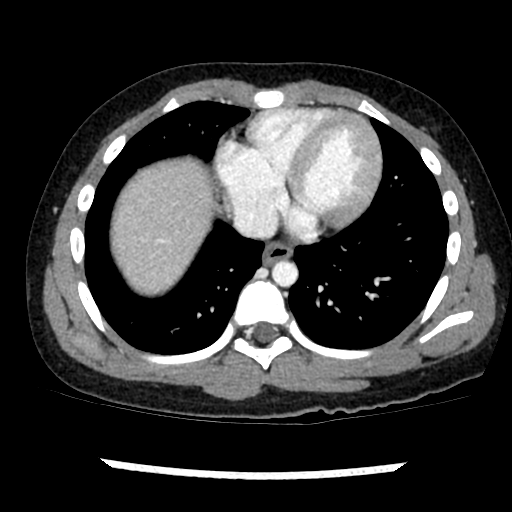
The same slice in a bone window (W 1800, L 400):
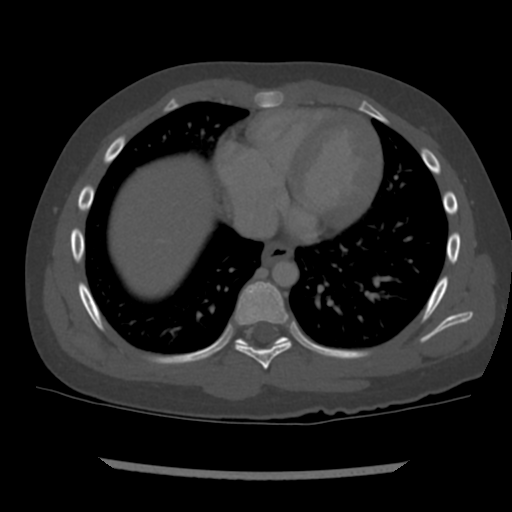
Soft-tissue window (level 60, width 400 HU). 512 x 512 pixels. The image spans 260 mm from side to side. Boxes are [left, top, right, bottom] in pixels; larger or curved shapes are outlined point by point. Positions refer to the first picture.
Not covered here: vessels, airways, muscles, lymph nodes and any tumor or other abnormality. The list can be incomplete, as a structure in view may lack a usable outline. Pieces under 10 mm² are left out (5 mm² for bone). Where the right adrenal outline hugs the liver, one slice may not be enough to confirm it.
Pediatric CT, axial slice, 10-year-old girl, IV contrast given.
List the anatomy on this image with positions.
| Label | Position |
|---|---|
| Vertebral canal | [253, 322, 274, 343] |
| Right lung | outline 193,102 217,102 244,108 248,113 222,132 207,158 195,151 165,155 136,167 126,177 115,194 107,218 107,252 115,272 130,294 152,302 174,293 219,222 243,238 261,242 263,248 259,266 242,285 223,330 213,342 183,353 147,351 128,342 108,322 90,290 86,276 86,219 100,181 130,140 155,120 |
| Left lung | outline 373,120 402,136 431,173 447,219 445,258 424,305 398,333 370,347 332,347 308,335 290,308 290,289 300,277 294,252 299,246 311,246 333,238 357,221 372,204 384,172 382,144 with a hole 375,275 393,278 389,282 381,282 376,288 371,281 with a hole 324,281 328,285 320,295 320,307 317,308 314,303 316,288 with a hole 366,289 377,291 380,297 370,301 363,294 with a hole 329,296 341,310 340,314 325,303 |
| Heart | outline 278,107 352,110 367,120 379,142 382,167 370,202 355,219 314,242 296,244 284,228 278,229 268,239 243,235 226,215 216,183 214,161 220,137 255,113 |
| Esophagus | outline 274,241 279,241 286,244 290,249 290,256 286,259 278,260 271,266 265,266 262,263 264,250 270,243 |
| Liver | outline 182,159 199,162 207,173 213,198 211,218 178,276 164,289 146,293 131,283 118,262 112,244 114,214 124,190 140,172 162,162 |
| Bone | outline 74,228 78,228 80,230 83,235 84,242 83,254 80,261 78,262 73,258 69,244 70,233; [77, 185, 94, 211]; outline 80,282 82,282 86,286 97,307 102,321 103,330 100,329 94,323 79,298 77,287; [103, 135, 125, 163]; outline 229,324 231,324 233,330 227,343 220,349 205,358 177,364 162,364 148,359 149,357 167,357 190,354 207,348 221,337; [164, 98, 178, 111]; outline 257,281 269,282 278,290 283,301 283,308 288,315 285,322 272,323 266,320 259,320 254,323 241,325 235,320 234,317 242,292 248,285; outline 282,336 286,337 291,342 291,346 288,349 276,355 270,361 265,369 254,358 238,351 234,347 235,340 241,338 256,349 269,348 278,338; outline 262,91 278,91 283,95 283,100 279,105 274,107 261,107 254,100 254,97 257,93; outline 292,321 295,322 299,331 314,344 336,350 366,351 369,353 362,357 349,359 325,356 304,346 294,337 289,328 289,325; [358, 100, 388, 123]; outline 465,311 471,311 473,313 471,318 466,322 458,323 447,327 424,342 421,342 419,340 422,336 430,332 449,315; [421, 148, 440, 174]; outline 444,276 447,276 448,278 448,285 445,293 436,308 424,321 422,321 422,316 430,296 438,282; [443, 191, 458, 214]; [447, 232, 460, 263] |
| Body surface (skin) | outline 204,62 322,62 362,68 419,90 447,111 473,147 510,221 510,300 489,358 477,375 446,391 416,401 368,411 318,413 285,419 208,420 170,417 119,407 70,388 49,369 36,347 29,324 25,270 32,222 60,155 89,115 118,92 162,70 |